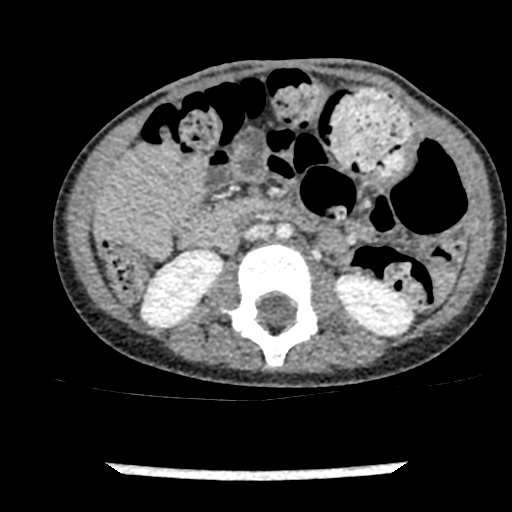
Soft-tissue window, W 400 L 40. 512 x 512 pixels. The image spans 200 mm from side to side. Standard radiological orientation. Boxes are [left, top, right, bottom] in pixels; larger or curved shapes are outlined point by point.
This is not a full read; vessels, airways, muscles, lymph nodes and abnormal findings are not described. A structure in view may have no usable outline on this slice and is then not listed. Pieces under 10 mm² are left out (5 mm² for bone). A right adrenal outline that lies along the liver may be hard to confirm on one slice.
Axial CT image, female, 4 years old, IV contrast given.
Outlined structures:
- Small intestine: outline 249,128 309,131 318,139 330,158 329,162 309,165 287,185 270,179 259,184 259,188 275,200 281,200 294,191 299,206 314,218 343,223 361,217 380,194 386,196 395,222 418,238 449,234 467,218 461,266 440,304 437,303 436,279 430,265 413,251 384,241 359,242 346,233 347,252 341,256 333,255 320,248 315,236 298,224 266,214 254,215 240,229 237,247 231,253 188,247 175,249 166,257 155,259 113,235 94,237 93,214 98,190 111,166 133,146 143,144 185,156 205,156 230,147
- Large intestine: outline 105,236 115,238 130,246 146,257 152,264 143,293 140,299 132,305 123,303 117,297 109,283 106,266 98,256 97,240; outline 282,66 301,66 324,83 357,83 398,97 424,128 444,144 456,161 469,199 462,221 439,235 411,233 395,217 385,189 368,178 356,180 357,202 347,219 330,221 309,213 299,199 300,177 316,164 331,165 334,161 313,130 279,124 269,106 262,117 249,121 231,144 206,152 180,153 168,147 150,145 141,138 142,124 156,104 175,100 216,82 261,75; outline 372,243 386,244 404,250 417,256 428,266 435,285 435,304 430,310 415,309 403,296 377,279 342,271 338,267 339,262 350,251 363,244
- Right kidney: outline 193,250 213,252 222,260 223,265 218,276 181,322 170,327 155,327 149,324 141,312 149,283 168,263
- Left kidney: outline 345,275 360,276 375,281 401,297 412,310 414,319 411,325 397,335 384,336 374,333 358,323 336,294 336,280
- Skeleton: outline 278,244 298,252 307,267 310,277 309,299 316,316 317,329 308,339 290,347 281,365 271,366 261,347 234,328 232,316 228,312 238,308 242,299 238,272 243,259 258,248 with a hole 272,290 279,290 298,303 297,322 277,337 270,336 254,319 255,300
- Outer skin contour: outline 320,58 362,60 396,72 456,116 485,148 510,207 510,216 507,215 510,252 480,315 451,346 413,369 378,380 321,388 272,389 201,381 146,365 108,345 90,329 72,305 54,254 56,202 64,178 78,154 118,114 201,72 249,61 296,60 301,63